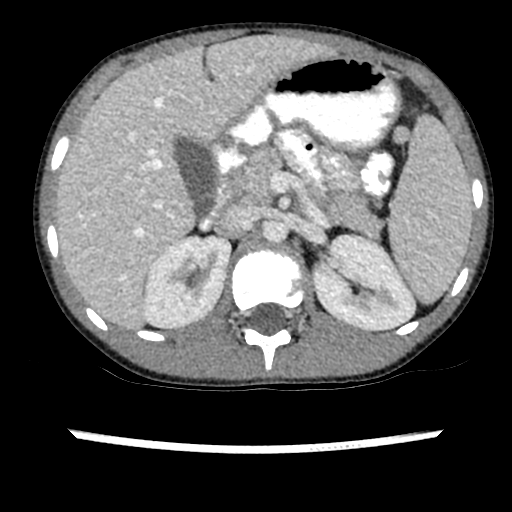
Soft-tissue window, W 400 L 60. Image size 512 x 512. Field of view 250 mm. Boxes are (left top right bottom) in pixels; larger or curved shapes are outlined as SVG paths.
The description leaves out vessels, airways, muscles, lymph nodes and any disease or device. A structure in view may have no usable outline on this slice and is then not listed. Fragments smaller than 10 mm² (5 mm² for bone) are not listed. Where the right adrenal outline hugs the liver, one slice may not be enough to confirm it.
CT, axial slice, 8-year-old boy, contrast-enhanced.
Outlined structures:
- Vertebral canal: (250 303 284 335)
- Liver: outline M255 35L300 38L336 51L300 62L281 73L210 141H203L185 131L173 135L171 158L193 211L194 224L149 266L141 294L143 324L136 329L117 325L85 300L70 277L61 253L57 189L74 139L100 95L126 72L197 46Z; area 80.1 cm²
- Gallbladder: (173 133 214 219); area 5.5 cm²
- Spleen: outline M421 113L434 116L448 133L463 163L471 198L470 230L461 262L448 286L431 303L421 301L408 284L395 259L388 229L395 193L409 153L408 142H394L393 131L399 125L411 131Z; area 27.0 cm²
- Stomach: outline M334 55L360 58L382 67L399 89L401 109L386 138L378 146L366 151L345 150L325 142L299 123L281 126L265 146L249 152L218 139L284 73L306 62Z; area 27.2 cm²
- Pancreas: (239 148 281 206); (327 191 381 237); area 7.9 cm²
- Duodenum: outline M215 140L243 150L248 155V158L242 165V188L240 192L230 202L212 228L207 232H203L198 228V224L213 208L216 195L215 164L209 152L210 145Z; area 5.0 cm²
- Small bowel: outline M290 126H300L323 144L347 154H365L381 148L387 150L393 157L394 166L389 194L382 208L375 209L359 192L340 189L329 196L325 210H322L302 178L285 169L280 151L273 145L277 133Z; area 13.5 cm²
- Large bowel: (403 103 419 117)
- Right kidney: outline M212 235L224 238L230 244L225 279L214 307L198 321L177 328H163L149 323L143 312L144 291L155 261L184 238L197 236L203 239Z; area 14.8 cm²
- Left kidney: outline M346 233L374 240L386 250L415 299L416 312L411 319L391 329L371 331L334 317L320 303L311 267L325 254L336 236Z; area 17.4 cm²
- Bone: (48 227 57 255); (52 138 67 168); (87 309 105 328); (139 330 162 341); outline M261 250L287 256L297 265L299 276L292 282L293 290L300 291L302 295L297 305L288 307L266 301L243 310L236 304L232 292L234 268L241 258Z; outline M247 330H254L265 336H271L281 330H285L289 335V340L275 349L271 365L267 367L262 349L258 345L247 342Z; (398 322 416 334); (452 270 467 293); (472 181 482 206)
- Body surface (skin): outline M233 22L322 25L359 34L401 50L419 60L448 88L479 136L493 189V233L485 269L469 301L451 325L415 358L391 373L365 381L308 385L197 388L154 381L124 369L92 345L66 317L48 285L35 244L34 188L48 131L66 98L98 62L121 48L176 30Z